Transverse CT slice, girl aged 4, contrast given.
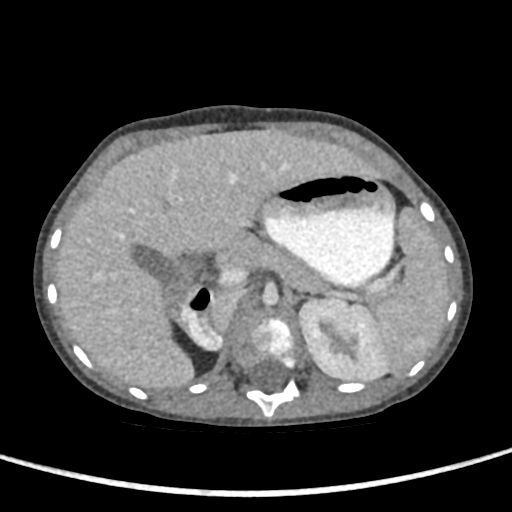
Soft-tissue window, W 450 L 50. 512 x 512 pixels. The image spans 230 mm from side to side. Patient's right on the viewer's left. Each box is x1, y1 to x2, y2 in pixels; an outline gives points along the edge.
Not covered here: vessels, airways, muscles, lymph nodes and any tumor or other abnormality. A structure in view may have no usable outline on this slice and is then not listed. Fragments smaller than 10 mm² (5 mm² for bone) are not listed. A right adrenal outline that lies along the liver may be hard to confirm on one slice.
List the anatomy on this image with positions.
Liver at outline [244, 129, 283, 130, 321, 138, 351, 150, 383, 173, 327, 171, 278, 185, 265, 195, 243, 229, 210, 249, 170, 253, 140, 241, 129, 243, 127, 254, 130, 260, 159, 283, 172, 336, 191, 361, 192, 378, 187, 383, 170, 387, 146, 387, 126, 382, 100, 366, 82, 347, 68, 324, 57, 285, 59, 248, 64, 228, 104, 175, 127, 155, 168, 140]. The gallbladder is at outline [136, 243, 144, 244, 154, 248, 173, 260, 177, 267, 177, 270, 172, 281, 165, 281, 156, 277, 143, 269, 133, 260, 130, 255, 129, 248, 131, 245]. Duodenum at outline [176, 282, 186, 285, 206, 284, 210, 287, 213, 293, 213, 300, 208, 317, 223, 336, 223, 344, 219, 349, 211, 350, 200, 345, 173, 320, 166, 306, 164, 288]. Stomach: x1=176 y1=257 x2=206 y2=283; outline [333, 173, 353, 173, 377, 179, 396, 202, 392, 258, 373, 279, 353, 290, 335, 285, 315, 273, 267, 238, 256, 224, 260, 206, 276, 189]. Pancreas at outline [243, 232, 249, 232, 270, 243, 291, 260, 318, 277, 330, 288, 320, 293, 303, 291, 292, 286, 272, 269, 263, 266, 229, 265, 221, 267, 216, 260, 219, 248]; x1=366 y1=289 x2=391 y2=309. Spinal canal: x1=249 y1=360 x2=288 y2=392. Left adrenal gland: x1=289 y1=295 x2=308 y2=305. Left kidney at outline [318, 298, 356, 302, 372, 313, 389, 359, 388, 374, 366, 382, 345, 381, 329, 377, 316, 365, 306, 347, 298, 315, 303, 304]. Spleen: outline [403, 207, 420, 214, 437, 236, 449, 280, 450, 303, 433, 348, 412, 366, 397, 372, 392, 366, 376, 306, 403, 283, 406, 275, 406, 257, 398, 233]. Bones: x1=48 y1=285 x2=56 y2=302; x1=51 y1=230 x2=60 y2=247; x1=74 y1=346 x2=91 y2=366; x1=130 y1=388 x2=145 y2=398; x1=190 y1=384 x2=205 y2=393; outline [290, 382, 293, 382, 295, 385, 298, 392, 297, 395, 289, 401, 284, 401, 280, 403, 275, 408, 272, 414, 268, 416, 264, 413, 261, 407, 247, 395, 248, 392, 253, 390, 258, 390, 266, 395, 280, 393]; outline [271, 320, 279, 320, 284, 323, 289, 331, 289, 340, 291, 344, 287, 349, 278, 354, 270, 350, 272, 333, 269, 330, 262, 330, 261, 328, 262, 326, 267, 326]; x1=339 y1=383 x2=363 y2=392; x1=410 y1=362 x2=423 y2=375; x1=420 y1=203 x2=433 y2=220; x1=444 y1=247 x2=453 y2=261; x1=448 y1=303 x2=455 y2=319. Skin surface at outline [215, 105, 301, 108, 330, 112, 354, 120, 386, 141, 446, 205, 461, 231, 469, 255, 471, 306, 455, 350, 438, 374, 420, 391, 382, 411, 356, 419, 279, 427, 222, 427, 171, 421, 121, 407, 86, 387, 60, 359, 40, 321, 33, 283, 36, 245, 50, 208, 91, 152, 118, 128, 146, 118].